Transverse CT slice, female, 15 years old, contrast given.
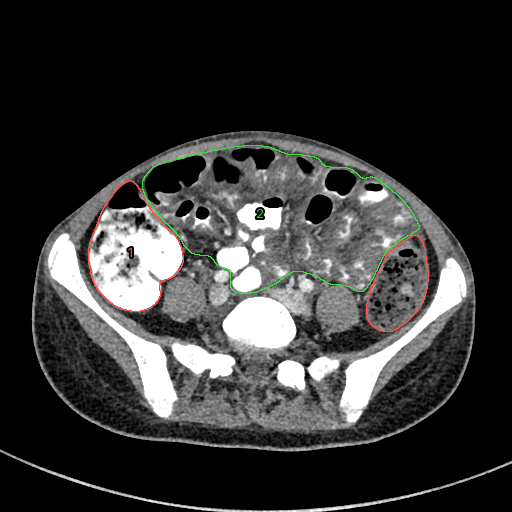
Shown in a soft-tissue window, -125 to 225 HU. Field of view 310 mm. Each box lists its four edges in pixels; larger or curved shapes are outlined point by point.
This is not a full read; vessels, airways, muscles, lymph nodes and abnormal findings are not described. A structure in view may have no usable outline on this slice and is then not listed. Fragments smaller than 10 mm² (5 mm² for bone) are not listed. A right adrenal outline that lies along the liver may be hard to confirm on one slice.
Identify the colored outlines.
1: large intestine
2: small intestine
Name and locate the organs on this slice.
Large intestine: outline (128, 180) (138, 186) (152, 211) (176, 236) (183, 255) (177, 273) (160, 283) (160, 296) (155, 304) (140, 311) (122, 309) (110, 303) (94, 285) (88, 264) (89, 242) (100, 213) (116, 188); outline (415, 234) (423, 242) (428, 270) (423, 302) (398, 328) (392, 331) (379, 330) (370, 324) (366, 316) (370, 288) (386, 254) (397, 244)
Small intestine: outline (242, 145) (262, 145) (288, 154) (314, 156) (326, 166) (347, 167) (363, 178) (375, 177) (405, 202) (419, 228) (386, 251) (363, 291) (293, 271) (259, 291) (235, 292) (230, 287) (230, 272) (207, 255) (191, 253) (156, 213) (144, 195) (142, 180) (153, 166) (161, 162)
Bones: outline (62, 234) (67, 234) (68, 240) (73, 245) (80, 275) (97, 304) (122, 327) (146, 341) (157, 344) (164, 353) (167, 373) (176, 397) (171, 403) (171, 411) (167, 416) (157, 414) (146, 397) (138, 365) (128, 343) (95, 311) (52, 277) (48, 257) (55, 241); outline (175, 343) (183, 346) (194, 345) (203, 349) (209, 354) (220, 353) (232, 357) (234, 363) (230, 366) (231, 372) (227, 375) (220, 374) (215, 377) (210, 376) (211, 370) (209, 368) (205, 368) (199, 373) (194, 372) (189, 367) (184, 365) (174, 355) (172, 346); outline (253, 297) (265, 297) (275, 300) (289, 312) (295, 325) (295, 334) (286, 345) (272, 348) (258, 347) (241, 339) (234, 339) (224, 330) (223, 322) (233, 309) (242, 301); left=278, top=360, right=304, bottom=389; outline (321, 357) (336, 360) (338, 364) (335, 368) (332, 368) (325, 372) (322, 377) (316, 379) (311, 375) (308, 369) (316, 359); outline (450, 258) (458, 264) (464, 276) (465, 295) (461, 294) (459, 302) (432, 320) (384, 364) (367, 403) (359, 409) (361, 413) (354, 421) (348, 421) (346, 411) (348, 407) (340, 404) (346, 386) (346, 370) (356, 360) (375, 354) (397, 341) (421, 319) (435, 297) (441, 272) (447, 266) (446, 262)
Skin surface: outline (237, 131) (270, 131) (302, 136) (339, 148) (369, 163) (419, 198) (461, 245) (471, 267) (475, 288) (471, 352) (455, 390) (426, 418) (399, 433) (370, 443) (304, 451) (154, 441) (121, 435) (96, 425) (70, 407) (47, 380) (32, 337) (32, 297) (40, 252) (53, 229) (136, 166) (198, 138)